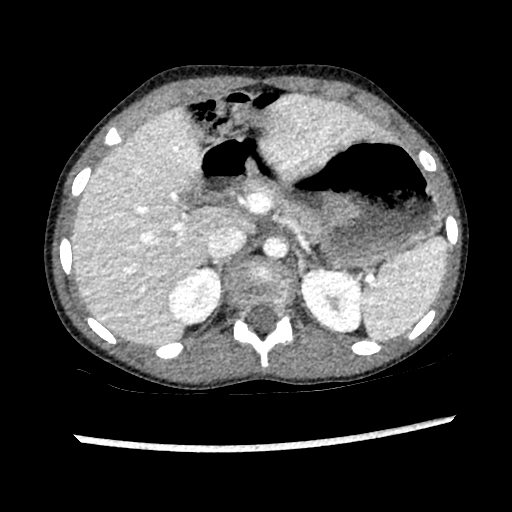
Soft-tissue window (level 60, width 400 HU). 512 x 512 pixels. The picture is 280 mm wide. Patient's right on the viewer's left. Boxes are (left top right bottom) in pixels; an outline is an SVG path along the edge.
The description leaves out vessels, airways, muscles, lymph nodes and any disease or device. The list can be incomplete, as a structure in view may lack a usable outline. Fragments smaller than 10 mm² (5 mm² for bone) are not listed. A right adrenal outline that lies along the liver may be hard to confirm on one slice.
Transverse CT slice, female aged 9, with intravenous contrast.
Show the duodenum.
Outline M233 137H239L247 161L257 174L259 182L222 201L188 207L184 202V192L198 175L202 152L212 144Z; about 9.8 cm² on this slice.
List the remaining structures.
- Liver: outline M173 108H179L186 116L198 147V169L181 194L182 203L190 210L218 206L235 208L250 216L256 228L250 233L234 225H219L208 233V251L202 262L178 279L167 294L170 316L184 326L180 336L170 343L150 345L116 334L88 309L76 282L72 240L78 203L101 161L137 129Z; outline M290 94L320 96L343 104L381 124L395 137L352 139L336 148L315 168L286 178L266 158L261 142L270 123V107Z; about 89.1 cm² on this slice
- Right kidney: outline M201 268H211L219 276L221 285L219 301L213 312L205 319L195 323H181L170 313L168 307L169 295L181 279Z; about 6.8 cm² on this slice
- Large intestine: outline M237 89L249 91L273 89L285 93L269 105L266 126L201 145L182 105L188 100Z; about 11.0 cm² on this slice
- Stomach: outline M247 133L255 135L263 157L286 180L316 170L335 151L350 142L393 140L412 155L425 175L441 210V226L425 239L368 267H343L328 252L327 233L321 219L305 204L267 181L252 166L241 140Z; about 42.3 cm² on this slice
- Spinal canal: outline M260 303L270 306L277 314V323L265 333L255 332L246 321V317L250 309L253 306Z
- Pancreas: outline M263 182H267L286 196L304 206L319 219L325 234L324 251L316 248L310 243L305 233L284 213L280 204L275 199L258 189V186Z; about 4.3 cm² on this slice
- Left adrenal gland: (297 252 314 276)
- Left kidney: outline M315 269L344 272L354 275L359 280L361 285V318L354 330L348 332L334 331L322 324L310 311L303 297L301 286L307 272Z; about 9.2 cm² on this slice
- Spleen: outline M433 236L442 237L446 242L443 279L434 301L416 323L401 333L383 340L371 338L363 317L361 297L365 288L377 277L387 259Z; about 17.1 cm² on this slice
- Skeleton: outline M64 239H66L70 243L71 248L72 262L69 273H67L62 267L59 255V246L62 240Z; (72 168 90 195); (87 318 116 343); (105 127 121 145); outline M173 342H178L182 346L181 350L176 356L172 358H161L156 354V351L159 347Z; outline M285 316L288 318L291 327L292 338L291 340H286L283 343L278 342L268 350L266 356V366L262 365L261 355L250 343L241 342L234 338V325L238 320L242 321L248 329L255 334L261 341H264L275 330L277 323Z; (255 267 270 280); outline M359 341H374L380 348L378 351L372 354H358L354 352L351 347L356 342Z; (408 310 434 339); (419 150 436 171); (446 216 458 243)
- Outer skin contour: outline M198 64H321L344 68L377 85L433 138L453 171L463 199L467 218V258L459 296L450 316L418 351L384 371L354 381L318 385L249 381L211 389H181L146 381L104 361L81 345L67 330L54 307L44 265L46 224L60 174L87 134L137 87L165 70Z